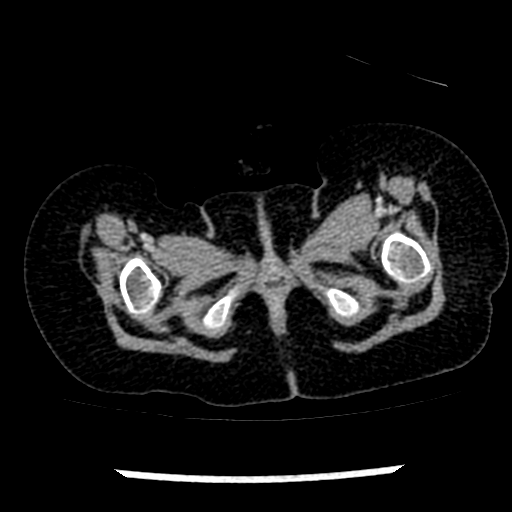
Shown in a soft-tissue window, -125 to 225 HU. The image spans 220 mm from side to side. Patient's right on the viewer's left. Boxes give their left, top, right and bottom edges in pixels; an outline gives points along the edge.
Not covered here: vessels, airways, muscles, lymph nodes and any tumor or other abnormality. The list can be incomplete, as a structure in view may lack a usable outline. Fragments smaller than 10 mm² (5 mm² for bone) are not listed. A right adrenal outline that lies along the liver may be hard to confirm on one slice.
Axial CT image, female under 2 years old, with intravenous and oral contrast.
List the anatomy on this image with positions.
| Organ or tissue | Where |
|---|---|
| Rectum | left=266, top=294, right=281, bottom=310 |
| Bones | left=120, top=258, right=160, bottom=312; left=204, top=296, right=231, bottom=327; left=327, top=289, right=357, bottom=314; left=381, top=233, right=430, bottom=283 |
| Skin surface | outline (370, 123) (408, 124) (440, 136) (465, 156) (491, 197) (505, 235) (505, 265) (487, 296) (489, 319) (485, 337) (469, 358) (451, 367) (390, 385) (336, 395) (298, 395) (226, 404) (165, 389) (105, 391) (83, 381) (59, 357) (32, 310) (26, 286) (26, 247) (38, 211) (64, 181) (94, 166) (130, 166) (149, 176) (155, 184) (158, 199) (174, 209) (187, 204) (200, 207) (209, 199) (226, 193) (260, 197) (282, 185) (305, 186) (311, 191) (326, 183) (317, 166) (321, 145) (344, 128) |